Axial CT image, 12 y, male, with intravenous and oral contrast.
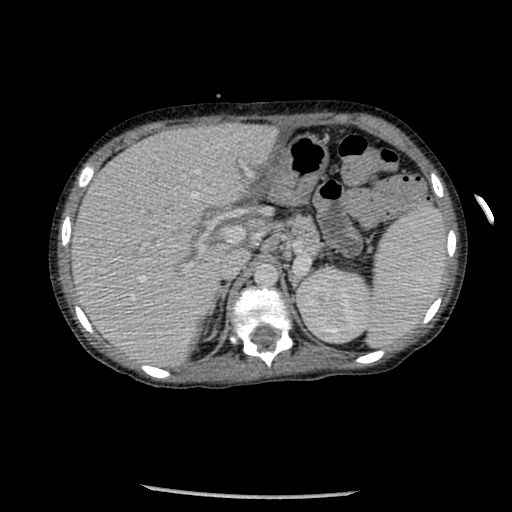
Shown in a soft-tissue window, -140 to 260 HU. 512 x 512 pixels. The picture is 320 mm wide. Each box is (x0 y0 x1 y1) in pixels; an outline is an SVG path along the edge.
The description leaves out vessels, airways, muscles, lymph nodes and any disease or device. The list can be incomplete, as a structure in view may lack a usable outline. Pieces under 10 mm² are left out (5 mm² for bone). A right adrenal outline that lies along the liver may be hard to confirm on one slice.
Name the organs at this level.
Spinal canal, liver, spleen, stomach, pancreas, small intestine, large intestine, right adrenal gland and left kidney.
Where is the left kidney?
Outline M323 267L355 272L369 291L370 315L367 326L359 335L342 343L325 341L313 333L304 321L297 304L298 285L313 271Z; 17.8 cm².
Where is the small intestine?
Outline M281 122H286L293 125L294 127L289 132L285 143L271 168L263 192L260 197L255 202L247 203L244 200L249 194L258 174L268 163L272 155L282 128Z; outline M327 177L338 180L342 184L341 201L343 209L362 240L361 254L357 259L350 258L332 249L322 238L312 201L317 188Z; 12.8 cm².
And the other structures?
- Spinal canal: (253 325 275 344)
- Liver: outline M222 123L270 125L279 129L262 164L252 166L237 156L247 186L244 194L221 207L205 208L199 225L190 234L187 254L179 265L182 271L197 263L214 244L238 246L220 262L219 285L185 359L174 366L137 361L94 327L76 294L70 254L80 201L96 174L140 140L166 130Z; 119.4 cm²
- Spleen: outline M426 205L435 206L444 223L445 264L439 286L423 315L406 333L386 345L373 347L367 342V333L372 318L376 243L389 225Z; 30.8 cm²
- Stomach: outline M302 132L311 133L323 142L329 155L327 164L308 203L304 205L275 203L269 200L266 195L270 178L287 145Z; 12.3 cm²
- Pancreas: (288 213 319 256); 3.4 cm²
- Large intestine: outline M349 132L361 134L377 148L396 150L400 155L399 171L422 173L433 201L413 207L369 229H361L346 206L344 194L347 185L339 174L340 159L334 150L339 140Z; 22.5 cm²
- Right adrenal gland: outline M223 289L225 290L224 316L221 327L213 340L201 344L200 342L205 339L214 328L216 317L218 314L217 309L213 314L208 330L203 336L202 335L212 306L219 292Z; 2.4 cm²
- Bones: (62 217 70 244); (76 307 91 331); (79 167 93 186); (142 365 168 377); (230 337 235 342); outline M264 287L277 293L285 313L284 318L288 320L287 335L291 340V345L287 349L278 352L272 358L269 365L259 356L250 355L244 351L243 340L237 331V325H243L244 320L239 318L235 312L236 303L246 290H261Z with a hole M263 324H268L275 328L280 335L276 340L273 351L259 352L257 346L250 341V334L258 325Z; (357 351 383 363); (424 299 440 322); (431 174 442 196); (447 231 455 255)
- Skin surface: outline M275 100H345L375 106L405 123L440 162L459 196L467 232L463 282L441 330L399 364L379 373L216 389L148 385L97 360L82 346L64 318L54 295L48 266L52 219L62 190L76 165L110 129L144 112L202 102Z